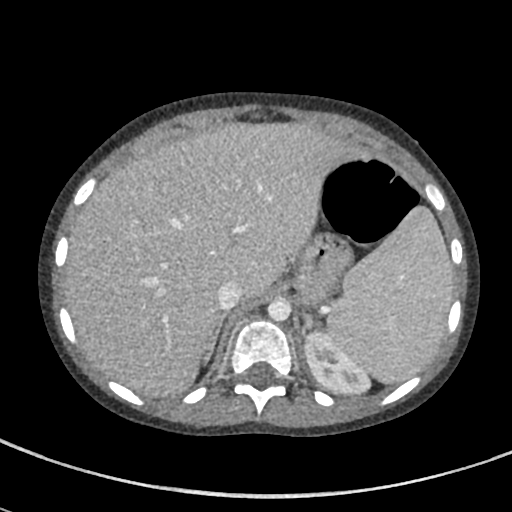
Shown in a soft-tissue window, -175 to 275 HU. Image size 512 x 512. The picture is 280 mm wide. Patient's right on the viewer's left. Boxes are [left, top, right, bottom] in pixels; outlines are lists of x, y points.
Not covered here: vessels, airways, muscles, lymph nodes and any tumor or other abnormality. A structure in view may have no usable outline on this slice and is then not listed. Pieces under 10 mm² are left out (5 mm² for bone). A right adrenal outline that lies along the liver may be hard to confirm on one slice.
Axial CT image, 6-year-old boy, with contrast.
Outlined structures:
The liver is at outline 266,122 308,126 357,144 363,151 333,162 322,173 317,185 316,216 311,232 265,291 220,312 190,386 183,393 169,397 136,391 111,376 91,358 74,327 67,296 66,271 72,237 80,216 97,186 132,160 200,134. Right adrenal gland at outline 223,314 226,315 222,320 212,353 207,363 203,365 202,359 204,353 218,321. The spinal canal is at [249, 362, 273, 388]. The stomach is at outline 321,232 336,234 347,242 353,251 354,263 342,278 339,292 314,303 303,303 293,291 294,269 307,243 315,234. Left adrenal gland at [301, 315, 312, 335]. The left kidney is at outline 315,331 324,333 340,345 366,372 371,383 367,390 353,395 342,394 330,391 319,383 308,366 304,348 304,338. Large intestine: outline 356,155 373,156 386,162 421,196 420,202 384,238 366,246 358,245 332,229 324,219 318,200 320,180 327,169. Spleen: outline 418,206 430,211 443,238 451,268 450,298 443,331 431,357 408,379 389,384 373,377 328,332 326,324 333,308 332,301 342,296 345,277. The bones are at [55, 238, 68, 265]; [60, 308, 74, 341]; [74, 179, 94, 204]; [109, 382, 142, 404]; [184, 387, 205, 403]; [232, 321, 290, 375]; outline 239,384 250,385 260,392 269,387 282,386 285,389 285,393 283,395 271,396 266,401 261,410 258,412 254,401 247,393 236,393 234,390 235,387; [315, 391, 333, 406]; outline 413,378 418,378 419,380 417,384 407,393 393,401 388,403 382,403 386,397 402,384; [426, 186, 444, 209]; [448, 301, 460, 331]; [451, 239, 461, 263]. The skin surface is at outline 218,92 306,94 342,100 373,110 411,136 454,189 469,219 477,248 477,312 469,341 456,367 445,382 416,408 372,427 332,435 300,437 248,433 194,437 152,429 116,415 94,400 63,364 46,329 38,294 40,244 59,193 77,168 107,138 134,118 176,100.